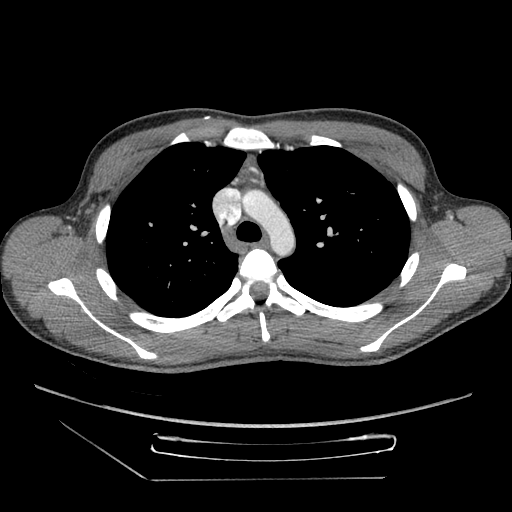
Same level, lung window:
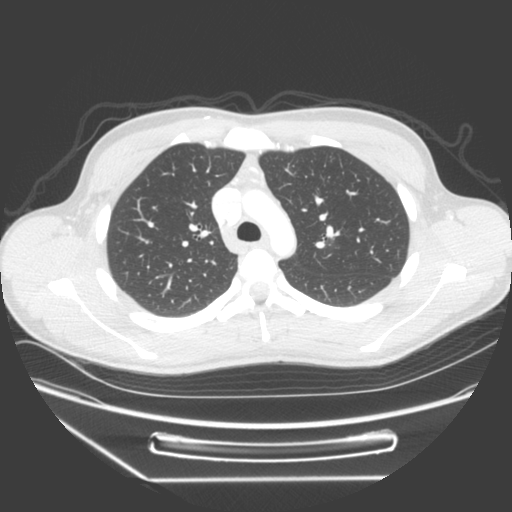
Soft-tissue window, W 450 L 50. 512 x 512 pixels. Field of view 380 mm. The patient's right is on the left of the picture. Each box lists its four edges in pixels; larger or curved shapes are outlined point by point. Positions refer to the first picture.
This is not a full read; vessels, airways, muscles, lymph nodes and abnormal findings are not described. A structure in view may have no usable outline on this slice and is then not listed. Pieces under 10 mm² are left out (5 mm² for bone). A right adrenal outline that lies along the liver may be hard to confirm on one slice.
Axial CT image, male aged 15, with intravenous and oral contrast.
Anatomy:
Right lung at outline (184, 142) (197, 142) (207, 148) (238, 150) (245, 156) (232, 179) (211, 198) (211, 212) (223, 243) (237, 256) (237, 270) (229, 286) (210, 303) (188, 315) (173, 317) (149, 311) (120, 288) (108, 266) (106, 236) (112, 210) (120, 195) (160, 153) with a hole (191, 223) (198, 227) (195, 232) (189, 228) with a hole (203, 229) (209, 233) (201, 238) (199, 233). Thymus: outline (249, 154) (253, 156) (258, 165) (263, 177) (262, 179) (256, 179) (249, 176) (239, 175) (240, 169). Spinal canal at left=250, top=282, right=268, bottom=300. Esophagus at left=250, top=239, right=268, bottom=248. Left lung at outline (314, 146) (340, 148) (379, 173) (394, 188) (409, 222) (409, 244) (401, 270) (382, 289) (354, 305) (330, 305) (307, 295) (293, 287) (278, 266) (281, 260) (295, 252) (296, 234) (288, 214) (266, 184) (264, 153) (268, 150) (293, 152) with a hole (316, 196) (323, 200) (320, 204) (315, 202) with a hole (329, 225) (340, 233) (329, 238) (325, 234) with a hole (317, 241) (322, 241) (324, 246) (318, 248) (315, 245). Bones: outline (61, 278) (67, 278) (72, 283) (77, 296) (98, 321) (116, 333) (130, 339) (135, 344) (146, 351) (155, 354) (156, 356) (154, 358) (140, 357) (130, 343) (104, 329) (84, 311) (77, 301) (69, 296) (57, 295) (54, 293) (48, 287) (48, 284) (51, 281) (55, 281); left=95, top=206, right=109, bottom=241; outline (99, 269) (102, 269) (109, 275) (115, 286) (116, 298) (114, 300) (103, 290) (98, 281) (96, 272); outline (254, 249) (265, 251) (272, 258) (276, 271) (268, 281) (253, 279) (249, 284) (248, 292) (254, 302) (252, 308) (247, 307) (225, 321) (220, 321) (214, 316) (197, 326) (174, 332) (157, 332) (141, 326) (131, 318) (134, 313) (146, 313) (163, 318) (185, 318) (203, 310) (224, 294) (235, 278) (239, 280) (242, 286) (251, 279) (240, 273) (240, 267) (247, 254) with a hole (240, 288) (241, 295) (225, 307) (224, 304); left=172, top=133, right=187, bottom=143; left=224, top=128, right=273, bottom=149; outline (260, 313) (264, 315) (266, 329) (269, 334) (269, 338) (266, 341) (264, 341) (262, 338) (261, 326) (259, 321); outline (280, 275) (295, 290) (328, 306) (335, 308) (349, 308) (377, 303) (381, 308) (371, 317) (357, 322) (329, 318) (314, 313) (308, 309) (301, 315) (297, 315) (288, 309) (285, 309) (277, 302) (272, 302) (269, 305) (266, 303) (269, 295) (269, 285) (271, 283) (276, 285) (276, 280) with a hole (277, 284) (291, 297) (284, 299) (276, 288); left=311, top=136, right=339, bottom=146; outline (451, 263) (461, 265) (466, 269) (465, 277) (462, 280) (451, 280) (442, 284) (430, 301) (412, 318) (394, 328) (384, 338) (376, 350) (362, 351) (360, 349) (361, 347) (375, 341) (390, 328) (408, 316) (410, 316) (421, 307) (433, 293) (440, 281) (441, 275) (446, 266); outline (400, 185) (408, 191) (414, 201) (416, 208) (415, 219) (412, 219) (409, 216) (400, 197) (398, 192) (398, 186); outline (415, 253) (418, 255) (418, 264) (415, 271) (410, 279) (404, 285) (401, 285) (402, 270) (409, 257). The skin surface is at outline (183, 108) (209, 108) (251, 116) (314, 108) (349, 108) (395, 120) (423, 143) (446, 189) (464, 198) (488, 202) (507, 216) (511, 232) (509, 289) (481, 314) (396, 359) (375, 365) (260, 361) (184, 373) (153, 373) (83, 359) (41, 341) (18, 322) (2, 295) (1, 237) (24, 216) (66, 200) (76, 188) (91, 151) (110, 131) (141, 116).